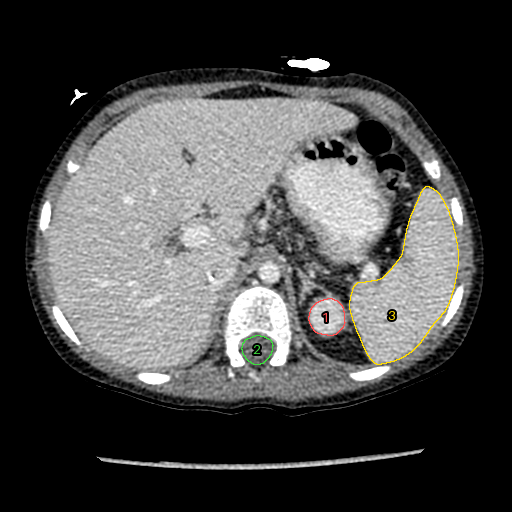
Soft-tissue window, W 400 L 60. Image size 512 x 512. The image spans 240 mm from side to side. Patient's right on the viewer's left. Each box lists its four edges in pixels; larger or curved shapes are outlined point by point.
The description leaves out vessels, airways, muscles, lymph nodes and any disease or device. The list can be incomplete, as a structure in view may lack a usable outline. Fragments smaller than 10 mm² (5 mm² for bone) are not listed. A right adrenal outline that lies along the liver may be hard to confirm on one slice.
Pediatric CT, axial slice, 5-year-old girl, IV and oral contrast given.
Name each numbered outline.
1: left kidney
2: spinal canal
3: spleen
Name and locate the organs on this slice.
| Organ or tissue | Where |
|---|---|
| Liver | outline (259, 97) (330, 104) (351, 113) (357, 124) (340, 133) (307, 139) (283, 156) (271, 183) (248, 212) (243, 226) (230, 233) (240, 237) (240, 257) (217, 295) (207, 339) (195, 357) (172, 367) (143, 368) (102, 353) (72, 326) (64, 313) (54, 281) (52, 237) (68, 186) (97, 142) (117, 123) (143, 106) (167, 100); about 104.2 cm² on this slice |
| Spinal canal | left=241, top=335, right=273, bottom=364 |
| Stomach | outline (325, 136) (341, 136) (358, 146) (379, 174) (391, 205) (389, 221) (375, 245) (353, 257) (336, 258) (323, 252) (292, 212) (283, 188) (282, 170) (290, 154) (299, 146); about 21.5 cm² on this slice |
| Left kidney | left=308, top=298, right=345, bottom=335; about 2.5 cm² on this slice |
| Spleen | outline (425, 186) (440, 194) (453, 224) (458, 249) (454, 288) (445, 311) (411, 352) (394, 361) (376, 364) (367, 355) (356, 331) (349, 309) (350, 295) (357, 282) (381, 278) (399, 258) (410, 215); about 24.0 cm² on this slice |
| Large intestine | outline (368, 118) (376, 118) (386, 125) (391, 142) (405, 163) (405, 180) (395, 195) (391, 194) (377, 165) (362, 148) (354, 134) (354, 128) (360, 122); about 4.6 cm² on this slice |
| Skeleton | left=39, top=202, right=50, bottom=230; outline (55, 306) (60, 309) (62, 315) (73, 330) (79, 342) (78, 344) (72, 340) (60, 327) (53, 314) (53, 308); left=68, top=163, right=76, bottom=170; left=139, top=372, right=168, bottom=384; outline (256, 286) (280, 295) (287, 305) (287, 322) (290, 332) (288, 352) (281, 365) (272, 365) (270, 360) (277, 347) (275, 340) (265, 332) (252, 331) (238, 344) (237, 350) (244, 360) (243, 365) (233, 366) (226, 352) (225, 331) (228, 325) (228, 314) (235, 299) (243, 291); left=351, top=366, right=388, bottom=380; left=424, top=160, right=439, bottom=178; left=442, top=287, right=463, bottom=325; left=451, top=198, right=462, bottom=224 |
| Outer skin contour | outline (305, 63) (314, 63) (334, 72) (368, 76) (397, 90) (426, 120) (463, 176) (481, 231) (483, 280) (475, 315) (454, 354) (432, 371) (387, 393) (334, 409) (177, 409) (129, 395) (71, 368) (49, 342) (34, 310) (26, 279) (25, 237) (32, 199) (40, 179) (80, 117) (111, 89) (148, 74) (208, 67) (282, 70) |